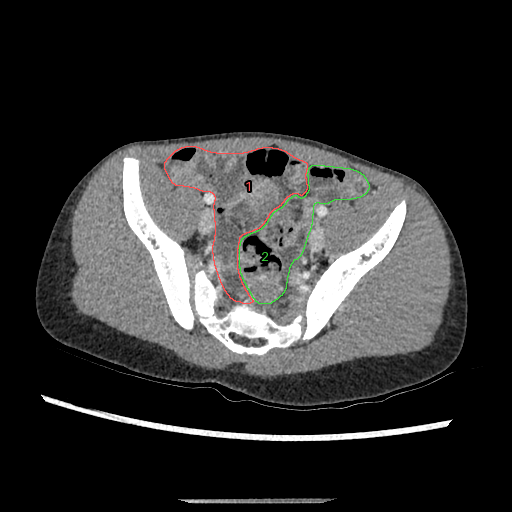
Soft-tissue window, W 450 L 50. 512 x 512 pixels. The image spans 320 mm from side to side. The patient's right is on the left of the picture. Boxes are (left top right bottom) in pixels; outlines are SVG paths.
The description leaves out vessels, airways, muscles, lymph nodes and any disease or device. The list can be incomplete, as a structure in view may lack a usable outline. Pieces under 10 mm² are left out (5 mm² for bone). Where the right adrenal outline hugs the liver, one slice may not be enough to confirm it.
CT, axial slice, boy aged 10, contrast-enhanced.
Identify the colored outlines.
1: small bowel
2: large bowel
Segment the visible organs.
The small bowel is at outline M185 146L217 153H242L272 147L307 163L306 191L302 195L293 193L288 196L259 228L239 238L237 268L253 300L250 303L230 298L218 277L212 253L214 195L209 191L175 185L164 169L166 159Z. Large bowel: outline M311 165L356 170L364 175L369 188L360 197L314 204L310 231L301 255L289 268L284 292L271 303H258L240 273V241L260 229L289 198L294 195L301 198L306 194L309 189L307 172Z. Bone: outline M126 157L138 161L142 200L152 221L183 250L190 284L189 304L194 317L190 329L181 326L173 316L151 254L125 217L122 175L123 160Z; outline M202 270L217 291L213 314L218 319L224 318L237 306L243 305L256 313L263 314L278 326H287L301 316V320L298 322L301 327L299 337L285 347H273L260 355L232 351L208 331L200 321V316L195 308V275Z with a hole M231 331L248 337H264L268 342L258 348H247L230 339L228 334Z; outline M402 201L405 202L406 213L391 249L356 282L324 326L311 338L303 339L307 327V301L321 276L341 255L364 244Z. Body surface (skin): outline M226 132H262L321 142L399 172L428 194L453 235L466 283L465 334L457 356L445 370L416 385L377 397L327 405L291 406L262 401L217 385L182 383L143 375L72 349L48 333L36 305L38 273L54 224L79 182L102 159L124 145Z.